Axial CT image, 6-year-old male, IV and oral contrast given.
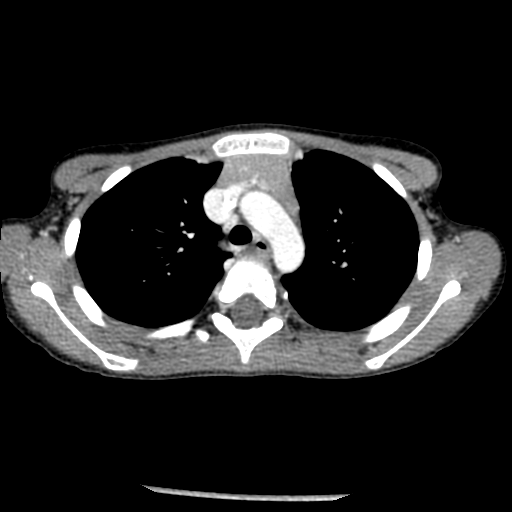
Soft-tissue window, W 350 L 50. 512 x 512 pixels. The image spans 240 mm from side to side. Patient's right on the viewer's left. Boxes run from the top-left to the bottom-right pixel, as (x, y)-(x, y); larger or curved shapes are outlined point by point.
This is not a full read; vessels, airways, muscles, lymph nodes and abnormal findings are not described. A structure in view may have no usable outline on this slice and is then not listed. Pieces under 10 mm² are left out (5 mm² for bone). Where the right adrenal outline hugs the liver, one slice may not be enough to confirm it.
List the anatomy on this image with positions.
- Spinal canal: (230, 294)-(263, 328)
- Right lung: outline (169, 158) (184, 158) (204, 165) (220, 164) (217, 177) (203, 194) (201, 206) (205, 216) (220, 229) (217, 248) (228, 255) (223, 260) (220, 278) (193, 315) (174, 323) (146, 327) (110, 315) (95, 301) (78, 268) (76, 248) (82, 220) (100, 197) (133, 172)
- Left lung: outline (312, 150) (334, 152) (370, 169) (407, 204) (417, 228) (417, 261) (411, 280) (382, 317) (358, 329) (324, 329) (309, 323) (292, 305) (282, 283) (282, 277) (294, 272) (306, 254) (292, 167)
- Thymus: outline (256, 154) (270, 154) (284, 161) (289, 186) (297, 208) (297, 222) (260, 177) (249, 177) (224, 185) (218, 185) (216, 183) (220, 168) (227, 158)
- Esophagus: (248, 237)-(272, 257)
- Bones: outline (38, 281) (46, 284) (50, 288) (60, 311) (89, 342) (106, 353) (127, 359) (136, 360) (137, 362) (135, 366) (129, 369) (111, 369) (107, 367) (101, 358) (63, 322) (51, 305) (46, 300) (35, 295) (31, 291) (31, 286); (64, 218)-(79, 255); outline (74, 286) (82, 288) (99, 308) (101, 312) (101, 319) (103, 325) (93, 322) (85, 314) (75, 298) (73, 291); (102, 166)-(130, 190); (152, 321)-(191, 337); (197, 330)-(208, 341); outline (215, 313) (221, 314) (228, 318) (236, 329) (241, 330) (259, 328) (264, 322) (272, 317) (279, 318) (282, 321) (282, 326) (257, 343) (251, 350) (247, 361) (243, 362) (240, 350) (235, 343) (215, 325) (212, 318) (212, 315); (213, 133)-(288, 156); (218, 260)-(275, 307); outline (451, 280) (455, 280) (460, 285) (459, 292) (453, 297) (448, 298) (444, 301) (422, 328) (407, 342) (389, 355) (379, 367) (369, 367) (366, 364) (368, 360) (384, 354) (390, 350) (412, 332) (426, 318) (438, 300) (443, 287); outline (405, 306) (409, 307) (407, 315) (402, 323) (393, 332) (381, 339) (374, 341) (366, 340) (371, 329) (376, 324) (399, 308); (374, 164)-(405, 196); (417, 240)-(431, 279)
- Skin surface: outline (240, 123) (281, 123) (389, 136) (413, 142) (429, 151) (439, 165) (440, 197) (446, 211) (461, 222) (489, 231) (507, 254) (508, 272) (493, 302) (464, 334) (433, 356) (389, 373) (348, 379) (251, 376) (137, 380) (108, 377) (59, 361) (14, 326) (1, 302) (1, 222) (31, 214) (43, 204) (52, 171) (64, 156) (97, 144) (165, 139)